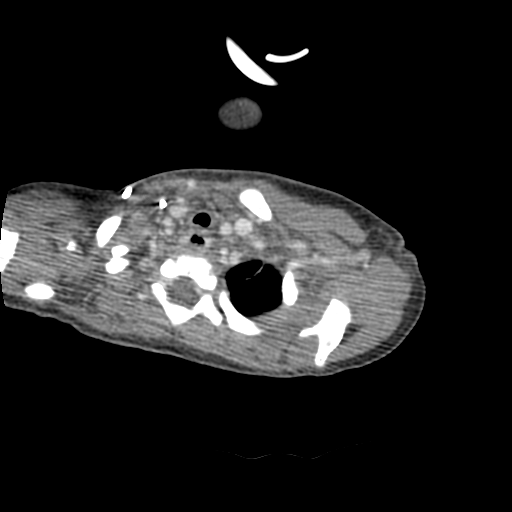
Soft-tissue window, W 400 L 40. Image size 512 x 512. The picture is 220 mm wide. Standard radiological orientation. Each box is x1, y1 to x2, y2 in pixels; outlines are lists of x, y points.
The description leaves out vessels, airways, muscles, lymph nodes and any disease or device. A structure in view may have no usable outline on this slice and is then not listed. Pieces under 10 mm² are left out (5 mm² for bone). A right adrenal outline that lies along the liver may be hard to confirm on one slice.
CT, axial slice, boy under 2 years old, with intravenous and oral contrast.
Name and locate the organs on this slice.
Spinal canal: outline [179, 277, 186, 277, 190, 279, 197, 289, 197, 300, 190, 305, 177, 305, 172, 301, 170, 297, 168, 285]
Left lung: outline [252, 260, 259, 261, 263, 265, 270, 265, 277, 271, 281, 280, 281, 299, 278, 305, 270, 310, 255, 315, 245, 315, 232, 302, 226, 274, 239, 264]
Esophagus: x1=181 y1=233 x2=209 y2=250
Bones: x1=0 y1=229 x2=18 y2=270; x1=25 y1=283 x2=53 y2=299; x1=96 y1=216 x2=120 y2=246; x1=106 y1=245 x2=128 y2=273; outline [157, 282, 163, 284, 163, 288, 166, 293, 166, 300, 168, 302, 171, 304, 182, 306, 188, 310, 191, 310, 203, 295, 210, 295, 215, 309, 221, 316, 219, 324, 214, 324, 202, 312, 196, 313, 192, 317, 181, 323, 174, 324, 166, 314, 163, 306, 152, 290, 152, 284]; outline [182, 255, 205, 259, 211, 266, 209, 270, 210, 274, 213, 275, 216, 279, 216, 283, 213, 289, 210, 290, 200, 287, 188, 275, 178, 275, 173, 278, 166, 278, 161, 274, 160, 267, 168, 259, 176, 261, 178, 257]; outline [222, 292, 226, 294, 229, 302, 235, 310, 254, 324, 260, 331, 258, 333, 244, 334, 232, 329, 229, 326, 227, 317, 219, 302, 219, 296]; outline [248, 189, 256, 190, 262, 195, 271, 213, 271, 217, 268, 220, 261, 219, 240, 200, 240, 194]; x1=282 y1=271 x2=297 y2=305; outline [334, 298, 343, 303, 348, 308, 350, 320, 345, 325, 342, 337, 338, 344, 327, 355, 323, 363, 318, 365, 315, 362, 315, 355, 319, 345, 318, 336, 316, 334, 301, 336, 300, 333, 304, 329, 313, 327, 322, 318, 331, 300]
Skin surface: outline [186, 169, 241, 170, 288, 178, 338, 194, 388, 224, 399, 233, 414, 256, 423, 282, 423, 304, 408, 333, 388, 353, 363, 365, 323, 375, 282, 377, 242, 373, 168, 353, 113, 343, 83, 333, 54, 317, 7, 304, 0, 278, 0, 229, 9, 190, 30, 182, 61, 182, 120, 191, 144, 178]; outline [239, 98, 245, 98, 252, 101, 259, 109, 258, 120, 253, 125, 244, 129, 234, 129, 227, 126, 220, 116, 220, 111, 226, 104]